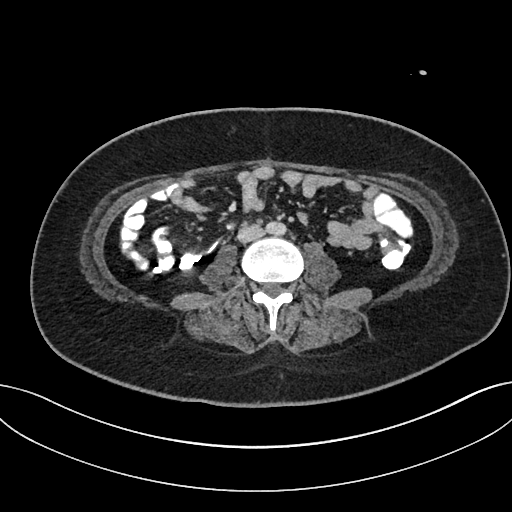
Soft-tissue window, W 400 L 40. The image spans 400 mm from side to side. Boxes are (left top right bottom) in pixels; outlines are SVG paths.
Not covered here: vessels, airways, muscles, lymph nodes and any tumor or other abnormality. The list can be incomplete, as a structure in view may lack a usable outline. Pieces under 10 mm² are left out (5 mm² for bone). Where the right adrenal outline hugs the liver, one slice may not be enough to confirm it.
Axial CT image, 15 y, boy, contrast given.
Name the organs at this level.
Small intestine and large intestine.
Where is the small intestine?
Outline M190 177L195 180L196 184L193 187L185 188L182 194L184 196H191L201 205L212 209L206 212H193L182 209L169 200L159 201L149 199L143 212L144 223L138 231L137 238L133 244L135 250L149 260V263L146 270H137L135 263L122 253L119 245L121 225L126 211L136 201Z; outline M162 225H165L168 228L169 235L166 237L170 241L174 255L173 266L170 270L166 272L159 266L157 260V249L151 242L152 232Z; outline M260 167H268L274 170V174L272 177L265 180L258 178L256 181V196L263 201L264 207L260 211H256L250 208L249 211L245 213L242 209V188L240 182L237 179V175L244 170L252 172Z; outline M286 170L340 177L355 181L365 189L376 187L390 196L409 219L412 236L402 237L394 230L373 231L366 234L373 240L366 249L332 245L327 240L330 234L327 230V222L332 220L352 225L363 218L364 193L361 190L351 191L343 181H339L330 186L320 185L312 196L307 197L303 193L302 181L295 186H290L280 175Z; (296 212 307 225).
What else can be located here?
Large intestine: (153 267 160 273); outline M226 232L227 233L209 253L202 255L190 267L186 269H180L179 264L182 255L189 253L193 256H196L200 254L203 250H208L214 242Z; (226 224 230 228); outline M381 233L393 234L407 242L410 246L409 251L403 257L402 263L395 269H388L382 263V254L377 242V237Z
Bones: outline M272 238L290 243L301 255L303 269L295 279L290 281H258L251 278L244 271L242 260L248 248L258 241Z; outline M259 291L263 292L272 299L286 292L292 295L291 301L284 302L278 308L276 315V324L274 329H271L269 325L270 314L267 307L263 303L254 301L252 297L255 293Z
Skin surface: outline M220 108H325L354 112L414 130L455 154L483 186L510 250V298L496 327L476 346L417 377L360 397L302 407L244 409L174 401L116 385L61 358L40 332L30 296V272L36 240L57 191L79 163L113 138L163 118Z